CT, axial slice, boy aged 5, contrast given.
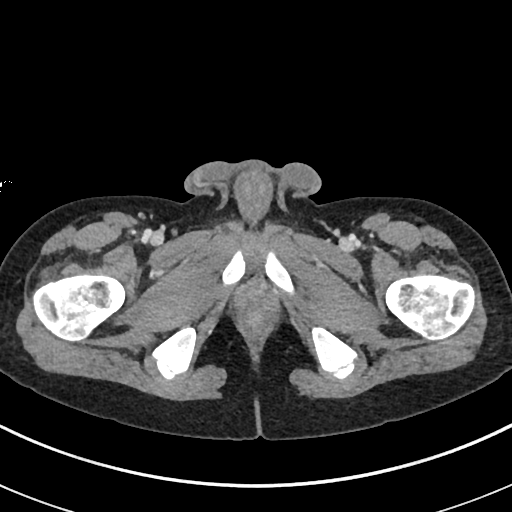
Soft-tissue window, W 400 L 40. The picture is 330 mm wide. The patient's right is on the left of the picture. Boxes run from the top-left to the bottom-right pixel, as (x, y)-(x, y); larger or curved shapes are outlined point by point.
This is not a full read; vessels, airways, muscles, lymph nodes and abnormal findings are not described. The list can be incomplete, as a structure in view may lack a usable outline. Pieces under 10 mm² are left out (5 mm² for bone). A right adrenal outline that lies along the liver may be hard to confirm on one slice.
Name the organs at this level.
Rectum, prostate gland, gonads, upper right femur and upper left femur.
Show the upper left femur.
Outline (420, 276) (448, 278) (466, 283) (473, 290) (473, 305) (467, 318) (454, 332) (440, 339) (427, 338) (414, 331) (393, 313) (386, 303) (387, 289) (393, 282); area 17.7 cm².
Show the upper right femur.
Outline (74, 276) (112, 278) (122, 286) (124, 299) (116, 310) (84, 337) (70, 340) (57, 335) (44, 324) (36, 312) (34, 297) (41, 287); area 17.7 cm².
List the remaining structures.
- Rectum: (246, 310)-(264, 334); area 1.5 cm²
- Prostate gland: (247, 286)-(264, 303); area 1.1 cm²
- Gonads: (195, 162)-(233, 180); (281, 163)-(320, 188); area 5.7 cm²
- Remaining bones: (152, 327)-(195, 379); (222, 251)-(244, 283); outline (271, 252) (287, 272) (291, 281) (291, 291) (287, 291) (280, 287) (266, 273) (265, 265) (268, 254); outline (317, 327) (323, 328) (355, 352) (356, 356) (351, 362) (354, 366) (353, 369) (345, 377) (339, 378) (334, 375) (334, 372) (328, 371) (322, 367) (312, 336) (312, 330)
- Body surface (skin): outline (250, 159) (274, 165) (299, 163) (308, 166) (320, 175) (322, 186) (318, 188) (318, 196) (327, 202) (362, 196) (414, 198) (440, 206) (468, 224) (488, 245) (510, 282) (510, 373) (469, 395) (413, 417) (368, 431) (302, 441) (201, 441) (167, 437) (77, 411) (1, 375) (1, 258) (37, 220) (64, 204) (83, 198) (138, 195) (176, 200) (184, 195) (186, 181) (198, 167) (215, 161)